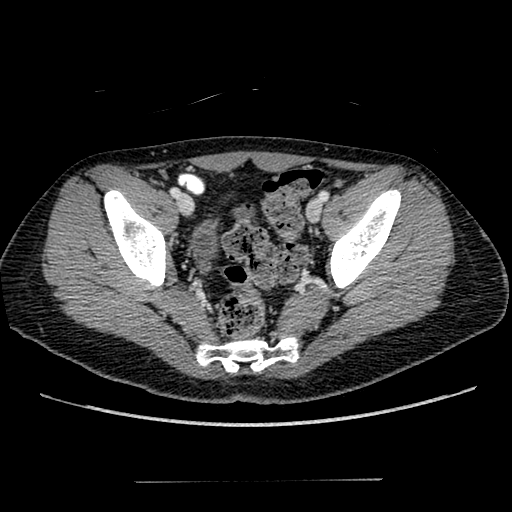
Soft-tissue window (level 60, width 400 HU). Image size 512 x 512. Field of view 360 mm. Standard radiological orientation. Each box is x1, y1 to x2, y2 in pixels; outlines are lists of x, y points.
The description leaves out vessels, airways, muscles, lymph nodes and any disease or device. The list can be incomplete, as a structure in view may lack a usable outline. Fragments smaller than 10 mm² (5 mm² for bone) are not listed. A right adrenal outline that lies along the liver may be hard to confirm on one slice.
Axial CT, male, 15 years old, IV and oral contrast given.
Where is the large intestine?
Outline [298, 167, 320, 168, 330, 177, 301, 204, 305, 228, 300, 240, 309, 245, 310, 261, 289, 285, 278, 284, 270, 291, 234, 287, 220, 274, 225, 260, 221, 236, 235, 223, 233, 211, 243, 205, 252, 206, 260, 223, 277, 240, 278, 233, 260, 209, 263, 195, 260, 185, 282, 170].
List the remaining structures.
Small intestine: x1=177 y1=173 x2=204 y2=193
Urinary bladder: x1=191 y1=212 x2=225 y2=259
Rectum: x1=218 y1=292 x2=264 y2=339
Bones: outline [110, 190, 118, 191, 140, 217, 161, 232, 165, 242, 166, 263, 164, 278, 160, 285, 154, 286, 147, 280, 140, 281, 142, 278, 135, 276, 119, 252, 104, 203, 104, 197]; x1=197 y1=337 x2=298 y2=372; outline [389, 190, 399, 192, 400, 204, 384, 244, 351, 283, 341, 288, 338, 287, 330, 267, 334, 244, 361, 220, 381, 194]
Skin surface: outline [214, 136, 299, 138, 392, 152, 424, 165, 476, 220, 503, 262, 510, 278, 510, 296, 500, 320, 490, 329, 436, 357, 368, 387, 333, 399, 294, 406, 252, 403, 194, 405, 162, 399, 100, 377, 55, 355, 13, 328, 1, 295, 1, 251, 28, 211, 61, 174, 80, 160, 101, 152]